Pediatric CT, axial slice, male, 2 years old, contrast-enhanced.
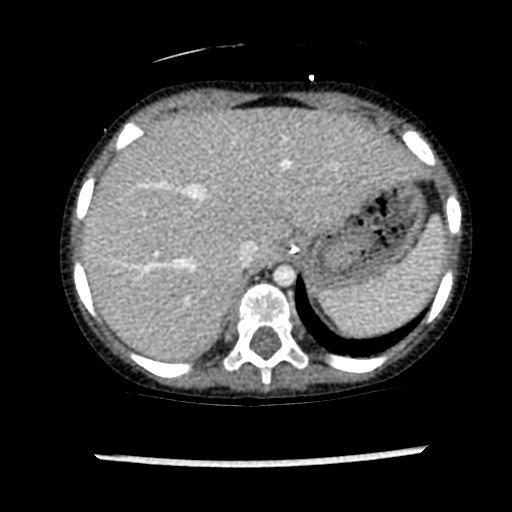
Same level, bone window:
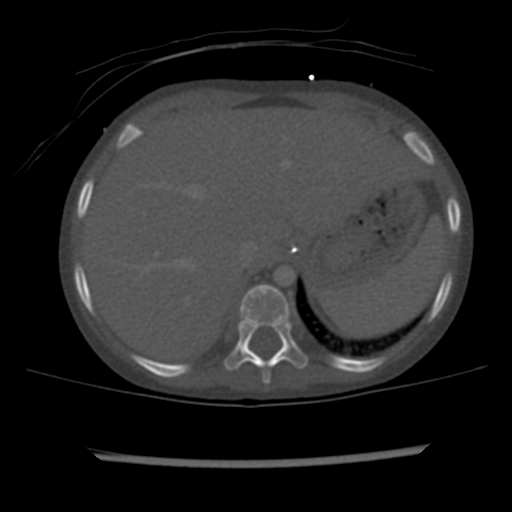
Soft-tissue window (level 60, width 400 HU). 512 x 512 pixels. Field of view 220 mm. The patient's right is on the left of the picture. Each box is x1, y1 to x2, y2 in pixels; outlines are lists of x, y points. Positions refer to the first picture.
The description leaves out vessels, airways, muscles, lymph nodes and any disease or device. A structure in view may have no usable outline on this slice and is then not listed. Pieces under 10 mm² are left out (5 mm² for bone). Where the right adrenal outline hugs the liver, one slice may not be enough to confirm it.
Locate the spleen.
Outline [435, 213, 443, 224, 447, 251, 441, 278, 429, 302, 419, 313, 391, 331, 362, 338, 345, 334, 318, 302, 318, 293, 368, 280, 398, 263, 411, 251].
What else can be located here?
Liver: outline [266, 107, 359, 116, 395, 139, 429, 169, 429, 176, 397, 181, 376, 190, 316, 239, 308, 241, 299, 234, 289, 236, 280, 245, 278, 256, 271, 264, 246, 268, 224, 313, 219, 332, 200, 353, 181, 358, 158, 358, 137, 349, 106, 321, 84, 264, 86, 217, 103, 175, 120, 153, 148, 133, 152, 122]
Spinal canal: outline [264, 329, 268, 329, 274, 332, 281, 341, 280, 345, 270, 355, 266, 356, 256, 352, 251, 345, 252, 335, 255, 332]
Esophagus: x1=283 y1=238 x2=306 y2=262
Left lung: outline [300, 285, 302, 286, 305, 294, 305, 300, 309, 308, 327, 332, 324, 336, 327, 339, 326, 343, 322, 343, 316, 338, 300, 315, 296, 301, 296, 296]
Stomach: outline [399, 183, 415, 185, 426, 204, 421, 230, 409, 250, 366, 278, 336, 287, 317, 288, 310, 277, 310, 263, 317, 243, 377, 192]
Skeleton: x1=74 y1=264 x2=93 y2=314; x1=77 y1=179 x2=93 y2=218; x1=116 y1=123 x2=142 y2=148; outline [133, 354, 163, 363, 187, 364, 189, 368, 186, 372, 177, 376, 163, 377, 156, 375, 136, 362, 131, 356]; outline [260, 284, 267, 284, 277, 289, 285, 298, 289, 308, 287, 319, 291, 325, 289, 334, 307, 358, 307, 363, 302, 368, 284, 359, 279, 361, 270, 370, 269, 383, 262, 381, 260, 369, 250, 361, 245, 361, 231, 370, 224, 365, 224, 361, 233, 351, 240, 336, 238, 324, 242, 319, 239, 310, 242, 299, 248, 290] with a hole [264, 325, 272, 327, 282, 342, 281, 347, 268, 360, 263, 360, 249, 348, 252, 334, 258, 327]; outline [332, 356, 360, 360, 369, 360, 376, 358, 384, 359, 379, 365, 369, 371, 350, 372, 334, 367, 331, 364]; x1=403 y1=131 x2=434 y2=164; x1=428 y1=273 x2=451 y2=321; x1=446 y1=197 x2=460 y2=232
Outer skin contour: outline [210, 79, 330, 80, 365, 86, 392, 98, 416, 115, 451, 159, 465, 188, 471, 212, 472, 251, 467, 282, 446, 329, 417, 361, 400, 374, 367, 387, 313, 397, 249, 400, 188, 397, 147, 389, 125, 379, 97, 354, 83, 335, 69, 307, 59, 264, 62, 217, 72, 183, 99, 138, 126, 109, 166, 86]